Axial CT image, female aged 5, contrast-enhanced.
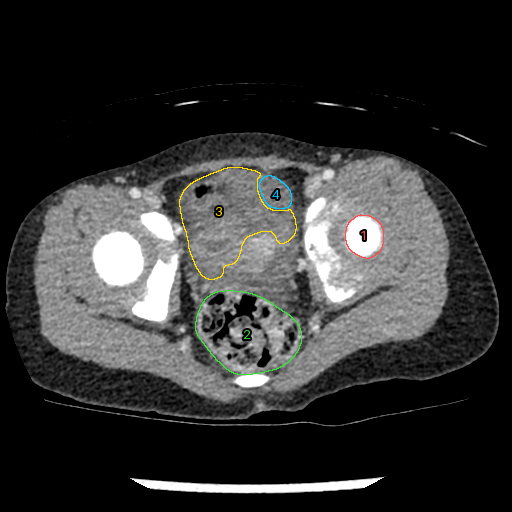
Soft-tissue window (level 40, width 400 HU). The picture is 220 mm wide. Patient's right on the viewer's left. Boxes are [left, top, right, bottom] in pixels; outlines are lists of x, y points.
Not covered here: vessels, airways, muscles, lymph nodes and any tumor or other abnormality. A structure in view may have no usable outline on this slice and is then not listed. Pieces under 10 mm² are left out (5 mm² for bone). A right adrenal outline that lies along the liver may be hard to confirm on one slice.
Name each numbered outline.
1: left femoral head
2: rectum
3: small intestine
4: urinary bladder
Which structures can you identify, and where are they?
[{"structure": "small intestine", "location": ["outline 227,167 259,172 257,190 261,200 273,210 290,209 296,229 284,243 279,243 270,231 248,236 237,260 226,265 220,277 208,279 200,274 190,254 179,199 190,183"]},
{"structure": "urinary bladder", "location": ["[259, 175, 291, 208]"]},
{"structure": "rectum", "location": ["outline 224,290 260,296 297,322 301,343 287,363 264,372 237,374 215,359 197,335 195,321 204,299"]},
{"structure": "uterus and cervix", "location": ["[225, 234, 276, 282]"]},
{"structure": "right femoral head", "location": ["[93, 231, 143, 286]"]},
{"structure": "left femoral head", "location": ["[345, 214, 383, 258]"]},
{"structure": "other bones", "location": ["outline 174,254 177,255 177,263 169,291 167,313 165,318 160,321 156,321 136,315 132,311 132,308 138,301 142,301 144,299 147,291 146,283 156,262 159,259 167,264", "[141, 212, 174, 241]", "[235, 374, 267, 386]", "outline 324,221 329,223 325,233 327,244 333,251 331,255 338,257 330,263 331,269 326,281 329,285 332,285 336,289 342,288 345,292 350,289 354,290 349,297 341,301 332,301 326,294 324,282 320,278 315,262 309,257 305,246 304,237 309,225 311,224 315,226", "[306, 198, 325, 222]"]},
{"structure": "skin surface", "location": ["outline 234,132 270,133 327,146 378,150 409,160 439,179 461,207 495,288 497,328 486,350 470,363 436,377 359,385 332,393 294,411 243,419 193,419 101,407 63,397 40,385 22,358 1,296 4,268 26,216 48,195 75,180 140,160 187,140"]}]